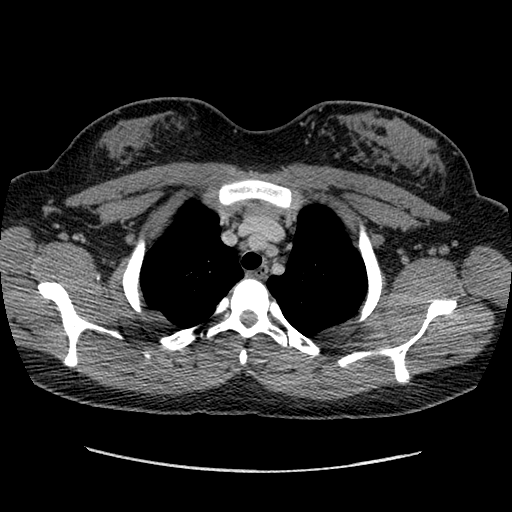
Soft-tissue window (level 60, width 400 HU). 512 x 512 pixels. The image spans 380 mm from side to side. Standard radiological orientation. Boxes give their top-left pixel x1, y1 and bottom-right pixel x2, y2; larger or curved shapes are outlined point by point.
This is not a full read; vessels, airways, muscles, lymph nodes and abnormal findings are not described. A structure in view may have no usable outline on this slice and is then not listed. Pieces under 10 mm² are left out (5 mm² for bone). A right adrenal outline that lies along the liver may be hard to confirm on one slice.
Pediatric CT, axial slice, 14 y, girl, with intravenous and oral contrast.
Outlined structures:
[{"structure": "spinal canal", "location": ["x1=241 y1=311 x2=256 y2=325"]},
{"structure": "right lung", "location": ["outline [189, 202, 196, 202, 218, 218, 219, 239, 226, 246, 225, 262, 237, 280, 206, 319, 190, 327, 181, 327, 147, 303, 140, 273, 148, 251, 170, 229]"]},
{"structure": "left lung", "location": ["outline [309, 206, 322, 206, 337, 219, 363, 262, 367, 285, 359, 306, 350, 317, 305, 335, 284, 316, 274, 296, 274, 278, 286, 270, 298, 216]"]},
{"structure": "thymus", "location": ["x1=221 y1=200 x2=282 y2=219"]},
{"structure": "esophagus", "location": ["x1=246 y1=265 x2=267 y2=278"]},
{"structure": "right breast", "location": ["outline [170, 99, 200, 102, 229, 121, 239, 132, 236, 150, 229, 154, 166, 160, 83, 187, 67, 185, 55, 177, 55, 163, 86, 127, 123, 107]"]},
{"structure": "left breast", "location": ["outline [334, 102, 390, 108, 441, 134, 469, 168, 472, 193, 468, 196, 423, 194, 373, 173, 313, 161, 286, 145, 286, 131, 292, 123, 316, 106]"]},
{"structure": "skeleton", "location": ["outline [43, 282, 53, 282, 59, 284, 66, 291, 75, 313, 81, 319, 106, 330, 114, 331, 121, 337, 116, 337, 107, 331, 100, 331, 94, 328, 87, 327, 83, 329, 79, 333, 75, 343, 77, 361, 73, 366, 67, 365, 64, 359, 69, 353, 69, 337, 64, 329, 61, 312, 58, 308, 58, 305, 52, 299, 46, 298, 38, 292, 38, 286]", "outline [141, 245, 143, 245, 144, 252, 139, 268, 136, 285, 139, 305, 139, 310, 136, 311, 126, 297, 123, 285, 123, 275, 127, 269, 129, 261, 134, 252]", "x1=145 y1=353 x2=149 y2=357", "outline [190, 328, 193, 339, 180, 349, 172, 350, 166, 347, 161, 341, 164, 337, 170, 336, 179, 331]", "outline [245, 279, 258, 281, 265, 288, 268, 301, 270, 303, 274, 302, 285, 320, 318, 349, 316, 354, 312, 356, 303, 352, 291, 346, 288, 340, 284, 346, 262, 331, 245, 337, 235, 329, 228, 328, 209, 337, 207, 335, 216, 329, 222, 321, 218, 313, 222, 300, 226, 298, 229, 302, 235, 287] with a hole [268, 309, 288, 329, 287, 338, 269, 322, 266, 315] with a hole [244, 310, 251, 310, 257, 315, 256, 323, 249, 328, 245, 327, 239, 320]", "x1=219 y1=180 x2=291 y2=207", "x1=239 y1=350 x2=246 y2=363", "outline [356, 352, 377, 353, 365, 355, 344, 366, 341, 366, 338, 363, 338, 361, 342, 358]", "outline [362, 233, 365, 235, 370, 244, 381, 277, 381, 290, 379, 298, 374, 308, 364, 319, 361, 318, 364, 306, 368, 298, 369, 280, 366, 264, 359, 247, 359, 241]", "outline [444, 299, 447, 301, 455, 300, 456, 306, 449, 314, 440, 314, 434, 317, 428, 323, 423, 333, 408, 347, 404, 355, 404, 365, 408, 373, 408, 378, 403, 382, 398, 381, 395, 375, 394, 361, 389, 355, 379, 352, 381, 349, 395, 348, 409, 341, 419, 332, 426, 318, 428, 308, 432, 303, 431, 301]"]},
{"structure": "outer skin contour", "location": ["outline [169, 96, 206, 102, 238, 125, 251, 130, 280, 126, 320, 102, 355, 100, 408, 112, 446, 135, 467, 160, 478, 189, 501, 204, 510, 219, 510, 294, 493, 349, 474, 386, 457, 397, 420, 411, 357, 419, 144, 413, 79, 403, 39, 386, 20, 354, 1, 294, 1, 218, 10, 187, 21, 174, 49, 166, 84, 127, 100, 116, 131, 102]"]}]